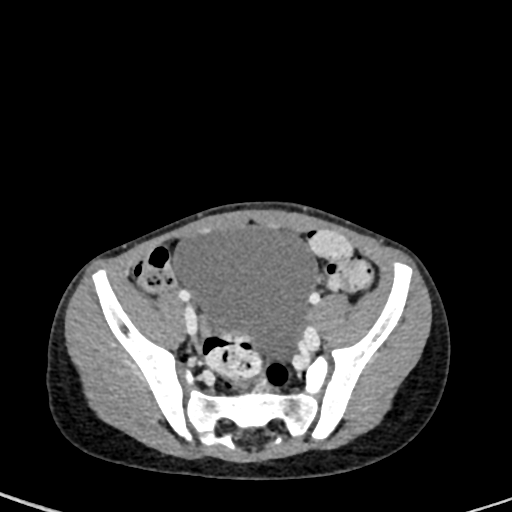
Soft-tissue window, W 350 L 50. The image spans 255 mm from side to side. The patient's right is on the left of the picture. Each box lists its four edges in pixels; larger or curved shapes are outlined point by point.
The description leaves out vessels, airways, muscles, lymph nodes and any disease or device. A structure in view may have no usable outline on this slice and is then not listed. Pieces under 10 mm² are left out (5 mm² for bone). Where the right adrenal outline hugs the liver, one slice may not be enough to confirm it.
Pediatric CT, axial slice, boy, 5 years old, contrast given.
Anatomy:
Large bowel: outline (160, 243) (164, 244) (170, 251) (170, 265) (177, 279) (178, 286) (160, 294) (150, 294) (143, 291) (136, 284) (131, 275) (131, 268) (141, 257); outline (223, 334) (245, 336) (258, 349) (262, 356) (262, 367) (255, 375) (244, 379) (226, 379) (216, 374) (207, 365) (202, 353) (203, 338) (205, 336); outline (314, 228) (332, 230) (342, 234) (354, 245) (359, 253) (373, 266) (374, 281) (370, 288) (360, 292) (337, 293) (325, 287) (329, 279) (324, 272) (327, 260) (315, 253) (306, 238) (306, 233). Bladder at outline (250, 227) (292, 232) (310, 247) (315, 258) (316, 280) (308, 297) (306, 325) (297, 340) (297, 351) (288, 361) (273, 354) (263, 354) (248, 335) (215, 333) (174, 268) (173, 255) (182, 240). Rectum at outline (269, 362) (282, 363) (289, 370) (289, 379) (283, 387) (250, 389) (237, 392) (227, 391) (224, 389) (224, 381) (241, 381) (251, 379) (258, 375) (263, 370) (264, 365). The bone is at outline (100, 270) (105, 272) (117, 301) (135, 328) (147, 340) (173, 356) (176, 377) (182, 391) (181, 405) (185, 427) (190, 439) (178, 433) (170, 424) (139, 366) (110, 328) (92, 277); left=186, top=372, right=192, bottom=382; outline (193, 390) (205, 396) (227, 398) (253, 393) (286, 397) (303, 394) (312, 397) (317, 408) (305, 430) (297, 435) (293, 435) (286, 421) (277, 416) (262, 425) (244, 427) (228, 417) (220, 416) (215, 420) (210, 431) (199, 431) (191, 422) (187, 411); left=201, top=433, right=233, bottom=448; outline (319, 357) (322, 357) (326, 362) (326, 372) (323, 382) (319, 389) (311, 393) (306, 389) (306, 374) (308, 368); outline (395, 263) (404, 264) (411, 269) (402, 312) (396, 324) (360, 372) (337, 423) (325, 437) (315, 438) (312, 434) (320, 419) (323, 398) (335, 369) (332, 351) (353, 346) (373, 327) (392, 290). The body surface (skin) is at outline (251, 200) (291, 201) (324, 210) (398, 242) (425, 265) (443, 301) (451, 343) (447, 382) (428, 423) (408, 444) (381, 461) (345, 473) (308, 479) (239, 481) (154, 473) (109, 463) (73, 446) (51, 417) (45, 383) (50, 328) (60, 298) (71, 279) (88, 261) (114, 246) (194, 212).